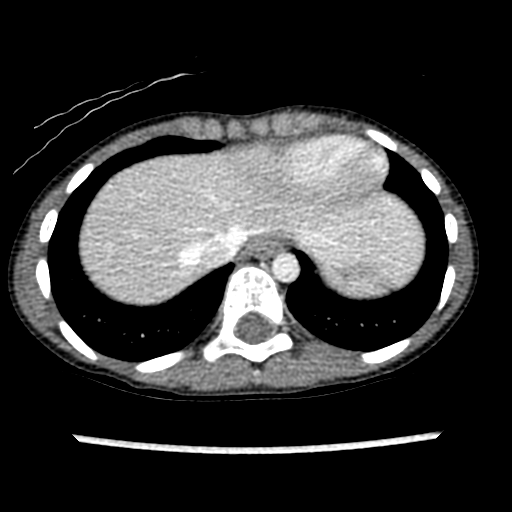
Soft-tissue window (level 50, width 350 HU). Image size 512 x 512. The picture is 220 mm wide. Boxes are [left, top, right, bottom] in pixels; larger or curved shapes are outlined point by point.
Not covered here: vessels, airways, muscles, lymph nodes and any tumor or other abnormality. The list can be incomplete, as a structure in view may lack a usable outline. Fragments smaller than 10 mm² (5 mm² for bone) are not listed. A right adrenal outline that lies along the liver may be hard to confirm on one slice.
Axial CT image, 4 y, female, with intravenous and oral contrast.
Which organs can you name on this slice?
Vertebral canal, right lung, left lung, heart, esophagus, liver, spleen and stomach.
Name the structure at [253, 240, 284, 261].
Esophagus.
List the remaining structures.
Vertebral canal: [234, 311, 276, 343]
Right lung: outline 127,151 134,152 137,157 112,172 97,188 77,228 75,254 89,288 104,301 121,308 154,310 173,302 208,276 216,276 223,287 215,310 193,337 157,355 141,359 125,359 104,353 72,327 56,301 49,264 52,235 69,199 93,172; [146, 137, 213, 155]
Left lung: outline 393,155 418,174 441,212 446,240 441,288 427,317 409,334 379,347 350,347 331,341 306,326 290,309 287,294 298,279 310,276 330,295 345,302 366,304 405,290 418,277 428,253 428,235 416,209 389,185
Heart: outline 328,134 353,136 378,147 386,159 384,179 367,191 337,202 311,199 287,184 276,169 278,153 304,138
Liver: outline 253,142 263,143 271,149 277,177 303,198 336,205 372,191 382,191 406,204 419,222 424,240 423,256 412,277 402,286 393,288 380,281 376,270 368,263 333,267 300,251 285,239 267,237 255,241 237,258 206,270 161,301 123,301 95,285 84,266 81,231 90,206 113,176 130,166 162,156 205,155
Spleen: outline 323,269 329,270 349,282 373,282 382,284 388,289 384,293 377,295 363,298 354,298 338,291 329,285 322,277 321,271
Stomach: [342, 266, 372, 281]
Bone: [36, 260, 49, 297]; [40, 210, 57, 241]; outline 61,322 64,322 93,352 96,357 95,359 92,359 85,355 76,349 68,341 60,328; [67, 164, 92, 192]; [137, 353, 181, 372]; outline 248,267 262,270 272,278 274,289 281,301 282,316 277,323 261,312 251,309 238,318 232,330 233,335 244,343 255,345 283,333 290,339 291,345 287,349 271,353 261,361 251,360 234,352 227,352 211,361 208,360 204,350 219,336 222,329 224,303 231,278 238,270; [362, 340, 408, 363]; [367, 130, 396, 150]; [422, 169, 440, 193]; [439, 266, 454, 307]; [445, 214, 457, 241]
Body surface (skin): outline 304,104 344,108 384,124 428,156 461,196 477,239 477,278 462,313 428,350 399,369 356,383 286,395 189,397 138,388 75,367 52,353 26,328 8,292 8,260 28,209 62,169 115,132 149,118 188,111 240,114